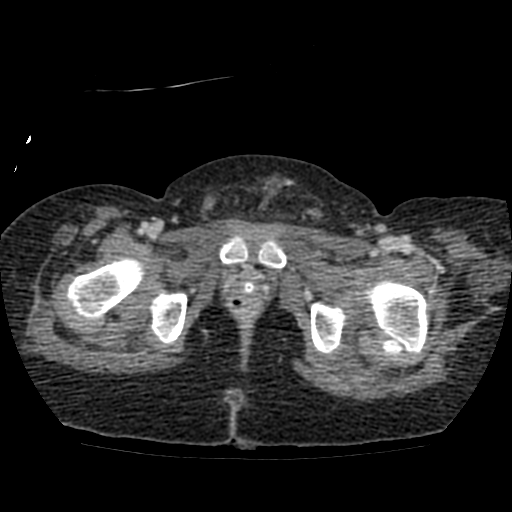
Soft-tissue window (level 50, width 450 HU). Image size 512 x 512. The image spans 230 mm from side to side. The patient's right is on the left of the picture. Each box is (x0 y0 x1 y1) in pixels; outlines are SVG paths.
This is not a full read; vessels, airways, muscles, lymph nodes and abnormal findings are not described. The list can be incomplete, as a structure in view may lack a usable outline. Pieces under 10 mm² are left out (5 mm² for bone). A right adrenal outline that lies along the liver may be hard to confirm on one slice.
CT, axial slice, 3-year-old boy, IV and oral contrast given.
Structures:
Rectum: (226 297 249 315)
Prostate: (232 278 260 298)
Right proximal femur: outline M128 258L135 259L143 268L144 275L139 283L122 300L101 315L84 317L77 313L66 294L72 279L106 264Z
Left proximal femur: outline M388 282L413 288L425 298L427 333L423 347L418 352L405 351L402 343L384 332L376 321L369 293L372 287Z
Other bones: (151 293 186 343); (220 237 247 263); (259 242 286 267); (311 303 344 352); (383 341 399 353)
Skin surface: outline M246 154L284 156L311 163L385 208L421 197L477 196L493 199L510 212V302L483 371L461 407L442 428L413 439L348 447L235 450L105 437L69 425L50 407L24 363L1 302V229L36 202L69 188L112 184L152 193L207 162Z